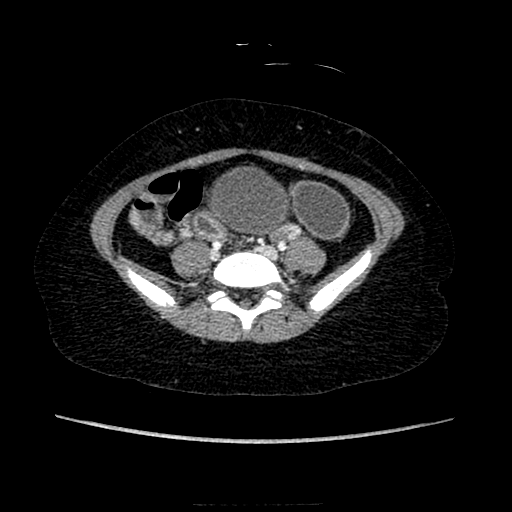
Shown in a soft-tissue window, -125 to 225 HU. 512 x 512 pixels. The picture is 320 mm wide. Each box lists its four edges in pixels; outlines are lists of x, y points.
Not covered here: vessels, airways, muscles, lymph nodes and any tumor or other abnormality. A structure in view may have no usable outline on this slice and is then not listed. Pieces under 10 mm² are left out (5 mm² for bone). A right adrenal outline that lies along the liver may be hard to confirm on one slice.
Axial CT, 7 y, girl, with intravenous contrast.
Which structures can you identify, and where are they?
| Structure | Location |
|---|---|
| Small intestine | outline (181, 168) (198, 168) (203, 172) (205, 179) (205, 198) (191, 220) (195, 235) (172, 246) (159, 246) (131, 227) (128, 221) (129, 209) (136, 196) (152, 180) |
| Large intestine | left=193, top=210, right=225, bottom=239; outline (303, 180) (319, 182) (329, 186) (346, 201) (349, 208) (349, 221) (338, 238) (327, 240) (314, 236) (296, 215) (292, 205) (290, 188) (292, 184) |
| Urinary bladder | outline (244, 166) (256, 168) (273, 178) (286, 194) (287, 213) (282, 222) (267, 233) (233, 229) (226, 225) (210, 206) (210, 194) (216, 182) (224, 174) |
| Skeleton | outline (129, 271) (135, 273) (163, 290) (173, 299) (174, 302) (172, 304) (166, 302) (165, 305) (163, 305) (158, 304) (150, 299) (139, 290) (132, 282) (129, 276); outline (217, 291) (223, 292) (223, 297) (226, 297) (233, 304) (243, 310) (254, 310) (260, 305) (261, 301) (266, 297) (279, 302) (281, 306) (259, 313) (252, 320) (250, 327) (248, 329) (244, 329) (241, 320) (235, 314) (225, 310) (212, 309) (211, 306) (213, 302) (209, 300) (208, 297); left=214, top=254, right=279, bottom=287; left=267, top=290, right=281, bottom=298; outline (367, 252) (370, 254) (370, 258) (367, 266) (363, 271) (346, 285) (329, 304) (321, 310) (314, 309) (310, 304) (314, 296) (327, 284) (332, 282) (353, 266) |
| Outer skin contour | outline (218, 98) (244, 98) (296, 106) (355, 126) (385, 145) (426, 188) (449, 225) (454, 261) (443, 285) (448, 313) (445, 334) (424, 362) (390, 379) (321, 395) (214, 396) (157, 389) (102, 375) (72, 363) (58, 350) (50, 335) (34, 278) (36, 249) (50, 218) (84, 176) (135, 131) (175, 110) |